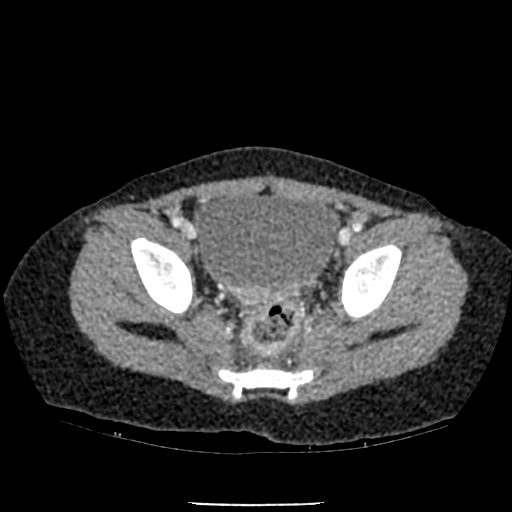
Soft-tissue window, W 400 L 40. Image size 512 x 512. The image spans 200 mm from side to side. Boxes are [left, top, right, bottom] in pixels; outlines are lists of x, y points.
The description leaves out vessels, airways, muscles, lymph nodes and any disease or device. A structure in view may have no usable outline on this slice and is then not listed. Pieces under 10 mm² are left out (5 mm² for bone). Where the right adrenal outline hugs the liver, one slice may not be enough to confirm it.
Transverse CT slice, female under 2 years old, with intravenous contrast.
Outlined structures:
| Structure | Location |
|---|---|
| Urinary bladder | outline 234,196 304,199 334,210 339,222 323,269 311,279 284,289 230,286 218,281 208,271 201,256 196,207 204,198 |
| Uterus and cervix | [231, 288, 267, 303] |
| Rectum | outline 283,295 291,296 301,304 303,309 301,329 294,341 282,352 271,357 255,355 243,344 240,335 241,327 253,313 274,298 |
| Skeleton | outline 138,238 144,238 170,250 187,268 191,279 192,294 190,302 183,311 173,312 165,308 148,293 140,277 131,249 132,242; outline 257,369 280,370 292,374 305,370 311,370 312,378 309,381 299,384 296,387 296,395 290,399 288,397 290,390 288,386 283,388 274,386 257,386 249,388 242,387 240,396 236,397 233,393 235,385 231,381 225,381 219,375 220,370 228,370 230,372 239,374; outline 388,245 395,246 401,253 398,268 389,291 380,304 370,312 359,317 350,315 342,302 342,286 346,271 361,255 |
| Outer skin contour | outline 242,146 284,148 336,162 409,190 447,215 510,243 511,271 506,302 510,306 481,375 453,414 429,427 402,435 326,446 293,446 243,433 162,432 111,423 64,409 43,395 28,371 1,303 2,288 24,252 44,231 64,217 140,176 197,156 |